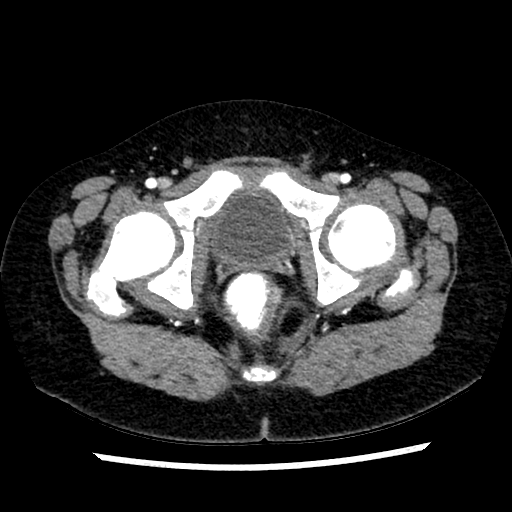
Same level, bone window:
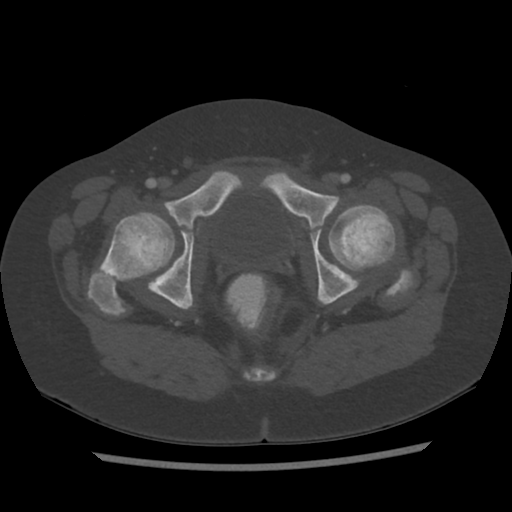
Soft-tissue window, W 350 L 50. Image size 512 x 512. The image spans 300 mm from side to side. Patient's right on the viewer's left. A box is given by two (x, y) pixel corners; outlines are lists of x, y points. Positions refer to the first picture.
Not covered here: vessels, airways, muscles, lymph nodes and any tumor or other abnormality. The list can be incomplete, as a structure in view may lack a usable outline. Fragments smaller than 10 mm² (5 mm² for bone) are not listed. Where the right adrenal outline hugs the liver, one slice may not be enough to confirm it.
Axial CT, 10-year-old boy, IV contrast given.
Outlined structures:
[{"structure": "urinary bladder", "location": ["outline (246, 186) (268, 190) (281, 204) (292, 236) (292, 251) (288, 256) (268, 264) (251, 265) (221, 260) (213, 255) (212, 240) (218, 214) (229, 196)"], "area": "17.6 cm²"},
{"structure": "rectum", "location": ["outline (243, 270) (265, 272) (283, 288) (273, 327) (268, 337) (258, 345) (249, 344) (239, 335) (221, 306) (221, 294) (225, 285) (235, 274)"], "area": "11.9 cm²"},
{"structure": "right femoral head", "location": ["outline (142, 212) (154, 214) (169, 225) (174, 236) (173, 252) (168, 262) (157, 271) (118, 280) (114, 289) (125, 304) (125, 311) (118, 314) (106, 313) (88, 297) (90, 276) (102, 264) (114, 230) (121, 219) (131, 213)"], "area": "16.7 cm²"},
{"structure": "left femoral head", "location": ["outline (364, 204) (380, 208) (389, 216) (395, 231) (395, 249) (387, 261) (355, 273) (336, 260) (328, 246) (327, 233) (335, 218) (342, 211)", "outline (402, 268) (409, 269) (413, 272) (412, 287) (410, 290) (401, 295) (394, 297) (386, 295) (384, 291) (400, 276) (400, 270)"], "area": "14.3 cm²"},
{"structure": "other bones", "location": ["outline (220, 170) (236, 175) (241, 181) (241, 186) (235, 188) (214, 213) (205, 217) (198, 215) (193, 220) (194, 243) (190, 271) (193, 300) (187, 309) (183, 309) (148, 288) (148, 283) (170, 267) (184, 250) (180, 227) (168, 213) (164, 203) (191, 193) (214, 172)", "(244, 370)-(275, 380)", "outline (275, 172) (284, 172) (292, 180) (312, 191) (339, 198) (336, 206) (324, 220) (319, 235) (318, 249) (328, 262) (335, 264) (358, 280) (358, 284) (354, 289) (330, 303) (324, 304) (317, 298) (318, 277) (310, 237) (312, 231) (307, 219) (290, 212) (270, 189) (260, 184) (266, 176)"]},
{"structure": "skin surface", "location": ["outline (236, 99) (269, 100) (321, 112) (370, 136) (448, 167) (480, 193) (510, 244) (510, 298) (489, 358) (475, 382) (462, 394) (408, 421) (343, 439) (314, 443) (184, 445) (132, 435) (93, 421) (46, 395) (37, 386) (22, 358) (1, 298) (1, 246) (21, 205) (55, 172) (114, 146) (170, 114) (200, 104)"]}]